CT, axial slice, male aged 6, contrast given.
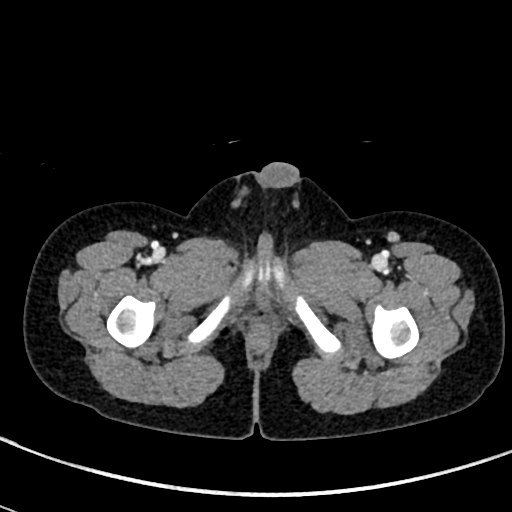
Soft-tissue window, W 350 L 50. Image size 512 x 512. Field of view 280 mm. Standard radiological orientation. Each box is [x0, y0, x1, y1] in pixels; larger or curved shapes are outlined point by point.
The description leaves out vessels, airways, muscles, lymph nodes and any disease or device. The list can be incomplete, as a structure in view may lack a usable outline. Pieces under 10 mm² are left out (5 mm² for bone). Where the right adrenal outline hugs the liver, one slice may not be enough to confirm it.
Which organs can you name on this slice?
Right proximal femur, gonad (testis) and left proximal femur.
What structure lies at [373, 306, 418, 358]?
Left proximal femur.
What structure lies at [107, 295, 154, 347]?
Right proximal femur.
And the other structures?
Gonad (testis): [238, 186, 248, 197]
Other bones: outline 226,297 228,298 227,309 216,326 203,339 196,342 191,341 189,336 192,332; outline 299,297 307,304 322,325 339,342 339,347 336,350 332,352 325,351 316,342 296,310 297,301
Outer skin contour: outline 272,163 293,166 351,214 365,216 398,210 428,214 460,227 482,245 499,277 506,334 497,375 475,402 457,413 433,421 355,437 313,441 273,441 260,437 208,439 113,421 57,396 44,385 26,353 24,302 36,256 58,225 82,210 112,202 138,201 171,210 185,210 222,180